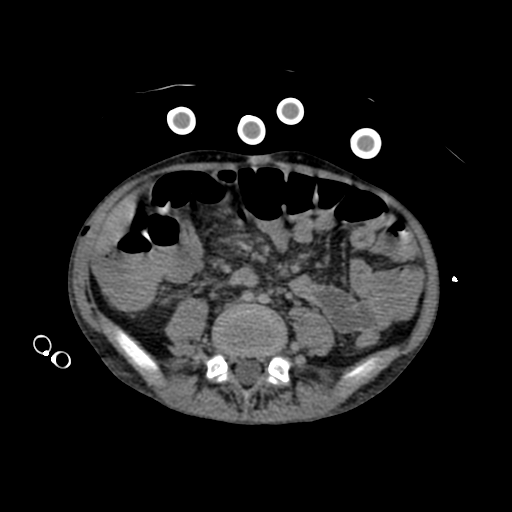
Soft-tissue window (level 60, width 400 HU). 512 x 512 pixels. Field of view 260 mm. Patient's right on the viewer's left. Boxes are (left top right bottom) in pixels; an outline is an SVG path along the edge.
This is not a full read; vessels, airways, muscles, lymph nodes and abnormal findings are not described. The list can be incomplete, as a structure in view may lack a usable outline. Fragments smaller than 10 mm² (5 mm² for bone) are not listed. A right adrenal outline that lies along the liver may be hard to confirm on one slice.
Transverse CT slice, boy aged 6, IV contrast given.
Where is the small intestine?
Outline M186 220H189L192 223L193 230L198 239L204 258L203 266L186 281L179 283L169 282L164 280L163 272L167 263L179 249L182 243L183 223Z; (228 268 259 287); outline M323 213H329L333 217L334 224L331 227L325 229H315L311 233L309 241L307 242H300L295 238H291L289 240L287 248L283 251L280 250L265 233L272 232L280 228H291L303 218L313 214Z; outline M394 215L401 216L407 224L423 262V283L415 311L408 319L382 328L341 332L317 305L296 293L289 283L296 276L307 274L318 284L336 286L360 298L362 295L355 293L350 285L352 261L362 259L371 267L393 261L357 247L351 241L350 233L357 227L383 229Z.
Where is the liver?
Outline M139 187L140 188L135 201L134 212L126 228L117 241L109 249L100 254H97L95 252L96 241L108 215L127 194L135 188Z.
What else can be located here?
- Large intestine: outline M254 166L310 173L363 188L390 206L389 216L383 226L373 227L343 223L332 212L324 211L292 223L286 219L275 229L263 230L241 222L226 199L216 205L192 206L180 216L181 237L160 267L152 303L139 313L117 311L107 303L90 264L121 239L134 217L140 197L149 191L160 173L169 169Z; (356 331 379 347)
- Bones: outline M117 331L122 332L131 340L152 361L155 367L152 369H144L135 364L128 353L115 339V333Z; (207 356 227 380); (268 358 289 383); (349 362 371 376)
- Skin surface: outline M197 149L230 150L240 156H259L266 151L304 152L391 196L417 219L431 242L439 268L437 314L417 354L381 392L352 409L322 419L274 425L235 424L195 417L166 407L121 381L104 364L80 329L70 305L68 266L74 243L93 209L118 184L140 170Z